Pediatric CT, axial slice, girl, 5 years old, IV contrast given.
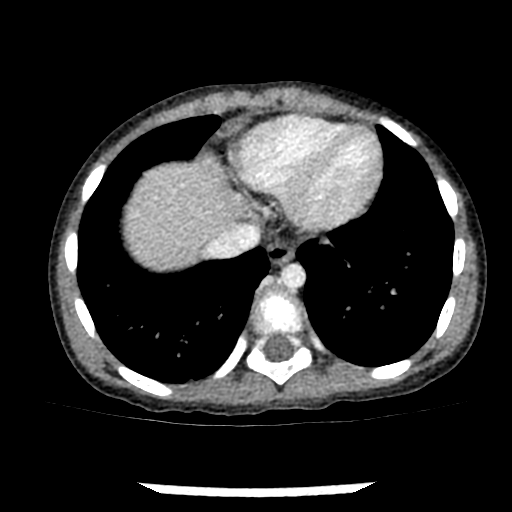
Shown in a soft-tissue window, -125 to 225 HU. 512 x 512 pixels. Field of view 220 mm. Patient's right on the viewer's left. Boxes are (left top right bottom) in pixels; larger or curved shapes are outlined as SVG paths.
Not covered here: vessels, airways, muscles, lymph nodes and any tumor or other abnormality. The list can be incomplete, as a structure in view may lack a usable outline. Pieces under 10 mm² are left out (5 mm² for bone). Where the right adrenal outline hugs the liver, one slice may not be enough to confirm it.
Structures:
Spinal canal: (263 336 293 361)
Right lung: outline M200 116H216L219 124L192 155L152 163L142 169L132 182L115 217L113 231L117 251L146 276L159 278L176 276L207 262L231 260L255 248L263 250L269 267L253 290L245 322L223 361L202 377L163 381L129 367L101 337L78 282L80 224L104 175L128 146L161 126Z
Left lung: outline M379 128H384L414 150L431 174L453 228L451 279L435 326L414 351L390 363L362 365L334 352L314 328L304 300L308 272L297 252L312 240L318 247H326L333 252L349 270L352 268V263L339 252L330 233L368 213L380 191L386 173V154Z with a hole M386 279L399 288L396 296H391L381 284Z
Heart: outline M287 113L357 122L374 132L382 156L381 176L373 200L357 217L322 233H306L291 223L265 216L232 182L226 168L228 142L256 124Z
Esophagus: (268 244 295 266)
Liver: outline M202 149L218 160L230 186L252 206L253 215L209 240L196 261L174 269L151 267L133 250L126 233V215L132 197L151 170L162 165L193 162Z
Bones: (65 235 77 269); (76 300 93 333); (82 167 103 198); outline M121 368H126L142 376L154 380L165 386L169 390V392L165 395H157L146 391L128 381L121 374Z; outline M240 340H243L245 345L237 362L224 375L219 376L217 374L218 371L231 355Z; outline M302 348L307 350L310 355L309 363L293 373L281 383H278L269 376L256 371L248 363V357L254 349L259 350L263 356L270 362H282L291 358L297 351Z; (262 296 297 330); (373 361 409 378); (384 121 412 143); (437 299 454 335); (439 181 457 214); (453 240 465 273)
Skin surface: outline M274 81L316 82L376 100L419 127L451 162L475 208L486 257L483 311L470 347L449 371L415 391L318 410L279 411L246 417L159 413L100 392L82 377L66 354L50 302L48 270L52 235L74 178L111 133L166 98L204 86Z